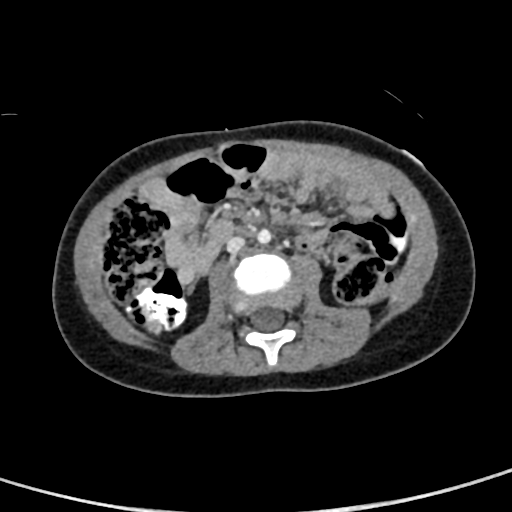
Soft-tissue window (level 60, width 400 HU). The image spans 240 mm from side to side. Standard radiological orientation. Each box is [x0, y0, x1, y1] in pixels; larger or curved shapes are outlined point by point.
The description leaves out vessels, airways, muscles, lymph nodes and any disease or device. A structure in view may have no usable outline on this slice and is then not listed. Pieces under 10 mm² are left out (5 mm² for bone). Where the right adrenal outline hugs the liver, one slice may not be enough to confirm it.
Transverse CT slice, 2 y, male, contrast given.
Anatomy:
Large intestine: outline 130,192 146,200 151,208 162,210 171,221 170,228 163,233 164,258 185,289 187,314 180,326 165,335 151,335 137,328 111,300 102,278 100,248 106,218 114,204; outline 389,194 399,201 408,223 408,242 396,264 395,286 376,303 342,305 334,299 331,290 335,269 331,263 332,250 327,227 343,219 366,221 376,213 392,218 395,205 389,199
Small intestine: outline 239,143 300,150 360,164 385,181 387,198 394,205 393,215 389,217 376,211 364,220 351,219 338,198 327,190 316,190 299,203 283,180 265,180 259,184 262,192 259,199 226,199 207,206 201,212 200,226 203,230 218,218 225,218 250,229 253,235 233,234 223,245 208,274 185,284 177,270 166,261 165,233 172,228 172,219 164,209 152,206 140,196 138,187 198,155; outline 298,227 324,228 326,230 328,242 323,251 319,255 314,255 311,253 301,251 295,246 294,237 297,233 296,228
Bones: outline 258,254 275,255 281,258 288,267 290,273 289,279 281,287 273,291 266,290 259,293 249,294 238,287 234,273 244,258; outline 284,329 293,330 295,332 295,335 291,340 284,342 279,347 277,351 277,360 273,365 268,363 266,353 261,347 252,345 248,343 246,340 246,336 251,332 269,334
Skin surface: outline 284,120 319,120 361,130 408,152 437,179 465,223 475,260 473,298 459,330 436,353 408,369 360,385 329,391 172,397 125,387 89,369 66,344 52,303 52,278 58,244 82,193 111,162 151,140 186,132 230,131